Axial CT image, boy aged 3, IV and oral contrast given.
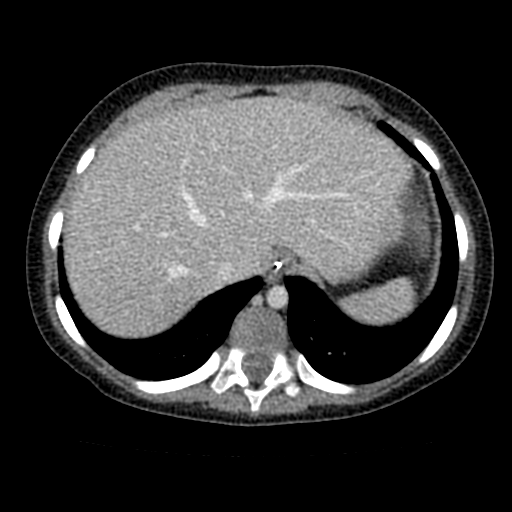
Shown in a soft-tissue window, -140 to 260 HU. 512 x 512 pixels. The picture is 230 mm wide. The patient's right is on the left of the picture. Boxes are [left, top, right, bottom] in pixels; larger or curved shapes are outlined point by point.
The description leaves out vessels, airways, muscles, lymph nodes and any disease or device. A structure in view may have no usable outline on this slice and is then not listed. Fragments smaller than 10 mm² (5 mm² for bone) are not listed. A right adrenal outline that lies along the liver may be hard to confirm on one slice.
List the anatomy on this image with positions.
The liver is at outline 228,95 284,96 327,104 366,122 408,155 413,164 413,177 409,187 383,219 375,262 357,280 333,284 324,280 296,254 281,247 272,247 263,254 258,271 205,293 164,330 141,338 116,337 105,332 79,305 64,262 64,224 76,184 106,143 133,120 179,102. The right lung is at outline 255,279 260,282 258,289 234,315 224,338 207,358 193,370 167,378 133,375 106,359 79,329 64,295 65,287 81,315 100,333 119,341 144,341 174,330 218,292. Vertebral canal at outline 252,353 264,353 268,356 270,360 269,373 262,379 253,379 244,370 244,361. Esophagus: [264, 255, 289, 275]. Left lung: outline 446,215 455,236 455,280 449,305 424,345 400,367 375,379 343,381 316,369 297,346 290,330 289,279 301,279 313,286 353,326 378,334 394,332 410,321 438,288 446,260. Spleen at outline 402,276 407,277 412,282 417,301 409,313 398,321 384,324 365,323 353,318 336,305 336,302 342,298. Stomach: outline 399,204 403,207 403,223 399,239 394,246 381,254 380,252 384,235 384,221 390,211. Bone: [48, 212, 62, 248]; [56, 298, 83, 344]; [77, 148, 94, 173]; outline 215,352 219,356 219,363 217,368 207,377 196,383 177,390 162,393 151,393 144,391 140,389 136,383 159,382 185,376 200,368; outline 233,349 237,349 243,353 241,358 241,369 254,391 259,391 266,387 264,382 271,373 278,354 284,357 287,367 291,372 290,377 286,381 278,383 261,399 256,410 252,409 252,404 248,396 243,387 238,383 232,384 219,393 212,387 213,382 220,373 221,368; [286, 383, 298, 395]; outline 300,355 318,374 328,380 346,386 351,390 346,393 333,393 306,383 300,377 297,367 298,357; [414, 139, 439, 169]; outline 452,308 455,308 456,316 447,337 431,356 423,361 420,361 420,358; [455, 214, 468, 259]. Body surface (skin) at outline 190,62 338,66 394,86 431,114 453,143 479,190 493,243 493,283 487,314 475,343 458,366 420,391 362,415 311,423 238,426 171,417 121,403 100,391 50,348 34,319 26,283 28,227 44,179 70,134 107,94 145,72.